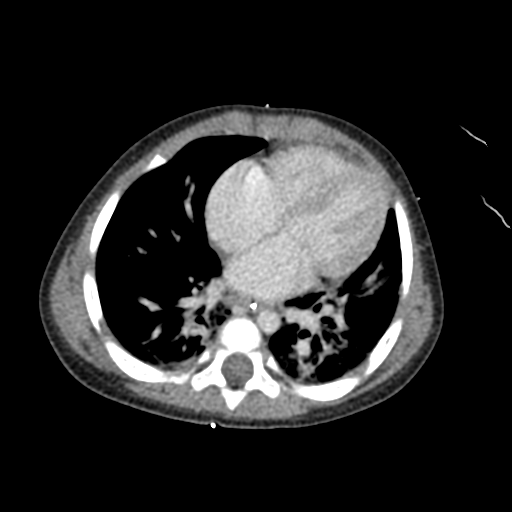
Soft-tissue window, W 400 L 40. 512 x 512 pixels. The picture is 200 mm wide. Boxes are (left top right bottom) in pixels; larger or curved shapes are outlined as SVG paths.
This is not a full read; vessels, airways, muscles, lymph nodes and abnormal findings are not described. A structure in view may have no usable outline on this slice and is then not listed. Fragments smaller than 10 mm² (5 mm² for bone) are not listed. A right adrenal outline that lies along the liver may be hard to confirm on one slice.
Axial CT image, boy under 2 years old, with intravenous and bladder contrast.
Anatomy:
[{"structure": "spinal canal", "location": ["(221 353 253 385)"]},
{"structure": "right lung", "location": ["outline M211 136L259 138L263 146L229 165L207 192L203 204V226L207 245L219 261V272L199 281L190 275L187 278L191 284L189 294L182 295L173 303L177 309L175 314L181 319L175 337L184 340L179 354L164 358L150 352L145 357L122 343L104 315L96 276L100 243L119 202L137 180L166 164L190 142Z with a hole M187 176L195 185L193 222L187 218L182 203L188 192L184 184Z with a hole M138 295L156 301L163 309L150 312L136 300Z with a hole M160 322L164 327L162 334L148 342L149 333Z", "(187 338 198 353)"]},
{"structure": "left lung", "location": ["outline M286 326H295L297 332L300 334L292 346L291 359L293 363V368L289 371L279 363L269 347L270 338L277 331Z", "(289 294 317 307)", "outline M390 211L395 216L401 253V281L393 316L360 362L338 377L322 379L317 369L336 350L335 341L331 337L326 339L324 332L339 336L347 329L344 315L351 294L344 283L376 247Z"]},
{"structure": "heart", "location": ["outline M285 141L329 146L365 164L383 186L387 211L373 250L343 280L327 289L267 303L250 293L235 290L227 283L222 260L208 241L204 206L212 186L228 168L260 150Z"]},
{"structure": "esophagus", "location": ["(227 293 262 315)"]},
{"structure": "skeleton", "location": ["(83 274 101 329)", "(90 193 118 252)", "outline M108 342L115 344L127 354L163 373L167 378L172 376L180 377L186 374L188 376L181 383H176L174 381L148 382L133 378L123 371L113 360L106 346Z", "(148 155 165 168)", "outline M236 318L249 320L257 328L259 342L251 351L261 354L263 369L278 384L279 392L275 397H270L260 389H252L245 398H242L231 409L217 385L211 383L196 390L191 384V380L211 364L218 350L227 348L221 341L222 331L230 321Z with a hole M235 351H241L248 355L253 363L254 374L241 389L232 391L227 386L220 368L224 358Z", "(198 352 208 363)", "(269 359 283 375)", "outline M346 378H356L357 382L349 391L340 397L332 400H315L300 395L295 390L296 387H308L319 385L320 386L323 384H328Z", "outline M398 320L401 323V327L391 349L383 360L371 372L366 373L368 366L370 364V356L375 347L389 328Z", "outline M396 203H399L405 214L412 245V270L409 286L407 289L408 290L405 294L403 291L404 287L402 283L404 277L402 270V249L400 246L401 243L400 233L398 230L399 229L396 213Z"]},
{"structure": "outer skin contour", "location": ["outline M224 105L293 107L339 117L378 140L402 168L419 205L435 255L443 293L442 321L436 341L420 369L385 400L353 414L307 426H212L155 415L106 398L82 384L55 353L41 317V284L51 254L81 202L107 170L148 133L184 115Z"]}]